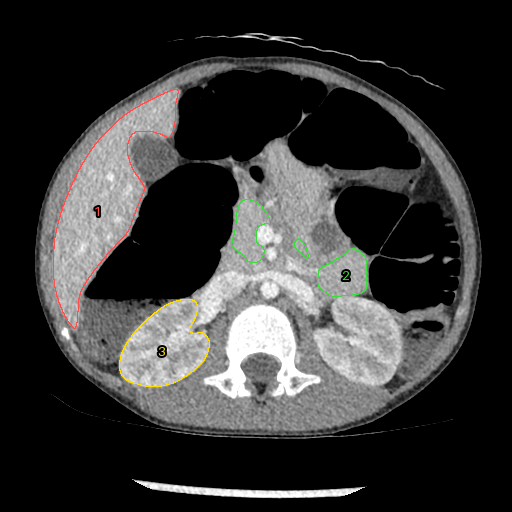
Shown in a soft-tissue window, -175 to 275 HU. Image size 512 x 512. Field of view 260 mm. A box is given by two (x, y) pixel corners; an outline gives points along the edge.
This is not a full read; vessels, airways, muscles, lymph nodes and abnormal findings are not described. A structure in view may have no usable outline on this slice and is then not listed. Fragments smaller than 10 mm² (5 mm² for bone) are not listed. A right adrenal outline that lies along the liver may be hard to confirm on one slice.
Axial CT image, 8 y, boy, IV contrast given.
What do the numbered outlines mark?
1: liver
2: pancreas
3: right kidney
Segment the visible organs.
Spinal canal: (243, 354)-(278, 379)
Liver: outline (172, 89) (177, 89) (178, 93) (171, 135) (166, 137) (152, 131) (136, 131) (129, 138) (129, 161) (144, 190) (128, 231) (83, 286) (78, 299) (77, 322) (73, 328) (62, 312) (53, 279) (54, 237) (72, 181) (91, 148) (119, 118)
Gallbladder: (129, 133)-(175, 180)
Stomach: (245, 163)-(267, 188)
Pancreas: (231, 199)-(269, 262); (294, 238)-(308, 258); (317, 248)-(367, 296)
Duodenum: (219, 248)-(243, 271)
Small intestine: outline (276, 141) (281, 141) (290, 157) (299, 164) (328, 175) (325, 187) (327, 203) (333, 220) (349, 242) (349, 247) (327, 261) (316, 263) (306, 243) (292, 232) (282, 218) (278, 196) (264, 160) (265, 151)
Large intestine: outline (264, 67) (280, 68) (317, 78) (330, 86) (350, 88) (386, 108) (399, 120) (422, 153) (419, 170) (404, 191) (419, 200) (439, 200) (455, 223) (461, 247) (461, 269) (457, 295) (449, 311) (448, 330) (432, 360) (409, 379) (398, 374) (403, 350) (400, 324) (386, 306) (371, 296) (369, 259) (347, 238) (332, 213) (327, 195) (330, 174) (299, 162) (282, 139) (271, 142) (252, 159) (229, 164) (239, 179) (240, 197) (234, 209) (232, 234) (221, 248) (214, 275) (196, 292) (170, 300) (153, 310) (129, 335) (112, 363) (93, 361) (79, 345) (78, 318) (84, 288) (130, 232) (146, 190) (180, 161) (174, 135) (181, 94) (188, 87) (201, 84) (226, 70)
Right kidney: outline (180, 299) (192, 299) (197, 304) (196, 315) (189, 330) (207, 336) (209, 347) (204, 360) (186, 376) (166, 385) (145, 386) (126, 380) (119, 370) (120, 355) (126, 342) (154, 312)
Left kidney: outline (348, 296) (377, 303) (397, 323) (401, 335) (399, 358) (393, 374) (384, 383) (365, 384) (341, 375) (324, 361) (316, 347) (313, 332) (318, 328) (332, 330) (345, 338) (349, 335) (334, 320) (331, 311) (333, 301)
Skeleton: outline (256, 305) (274, 307) (287, 318) (295, 342) (294, 365) (304, 374) (319, 377) (318, 382) (308, 384) (293, 395) (288, 395) (285, 391) (273, 395) (280, 383) (277, 373) (281, 362) (274, 355) (261, 351) (249, 354) (240, 363) (246, 378) (244, 387) (250, 394) (248, 396) (237, 395) (233, 398) (215, 385) (204, 382) (205, 378) (223, 373) (228, 368) (226, 347) (232, 323) (242, 311)
Outer skin contour: outline (281, 57) (314, 60) (352, 74) (407, 108) (446, 148) (469, 191) (479, 233) (479, 281) (471, 322) (453, 358) (429, 384) (384, 416) (361, 427) (323, 437) (302, 438) (223, 437) (164, 429) (139, 417) (87, 379) (67, 359) (54, 338) (42, 309) (35, 272) (36, 232) (44, 196) (58, 164) (83, 131) (102, 113) (136, 90) (180, 66) (205, 58)